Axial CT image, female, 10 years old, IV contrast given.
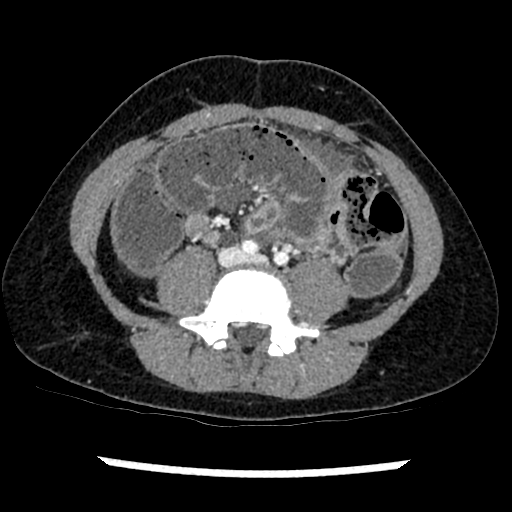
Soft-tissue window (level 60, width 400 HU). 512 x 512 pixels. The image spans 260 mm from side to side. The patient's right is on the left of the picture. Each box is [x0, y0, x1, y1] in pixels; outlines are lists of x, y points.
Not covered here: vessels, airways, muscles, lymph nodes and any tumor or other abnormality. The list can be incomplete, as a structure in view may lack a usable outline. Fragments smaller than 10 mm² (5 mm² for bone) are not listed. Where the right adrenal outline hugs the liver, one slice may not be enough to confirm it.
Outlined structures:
Large intestine: outline 144,160 154,163 159,189 179,216 184,230 183,244 169,255 158,273 152,277 135,273 119,260 114,251 111,232 111,214 116,197 136,166; [345, 249, 402, 297]
Small intestine: outline 242,122 260,123 285,132 301,143 333,176 346,169 373,176 378,188 389,191 403,211 408,232 405,256 388,247 369,245 355,250 343,265 337,265 328,253 308,252 289,239 279,239 264,247 249,237 243,239 242,219 265,203 271,194 265,185 255,182 250,185 251,197 241,201 235,211 223,211 213,206 205,212 196,211 190,215 179,212 162,190 157,168 160,149 182,138
Skeleton: outline 238,270 255,270 275,279 289,301 287,314 290,321 296,326 304,324 315,329 318,334 299,336 294,341 292,351 272,355 268,351 271,334 268,324 231,322 227,326 225,344 221,348 209,344 198,333 181,324 183,318 201,314 220,282
Outer skin contour: outline 219,55 300,60 347,76 384,105 445,179 477,233 497,293 497,325 489,351 461,382 436,395 386,409 279,421 234,421 119,401 46,371 21,351 1,300 1,267 57,175 110,113 141,85 184,62